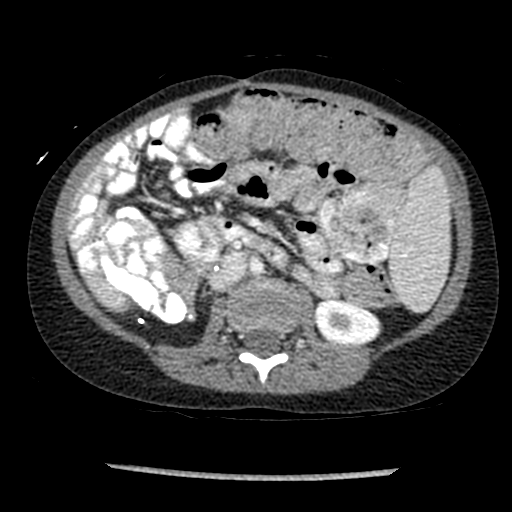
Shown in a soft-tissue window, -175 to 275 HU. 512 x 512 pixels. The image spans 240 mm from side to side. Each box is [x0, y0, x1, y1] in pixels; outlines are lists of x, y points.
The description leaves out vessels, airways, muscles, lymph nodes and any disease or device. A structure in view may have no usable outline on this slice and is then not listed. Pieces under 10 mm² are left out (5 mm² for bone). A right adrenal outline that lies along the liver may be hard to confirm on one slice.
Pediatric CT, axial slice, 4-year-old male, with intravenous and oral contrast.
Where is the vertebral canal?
Outline 265,330 270,330 275,333 279,340 279,347 274,353 270,355 260,356 252,352 246,346 245,339 252,332.
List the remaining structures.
Small bowel: outline 185,105 191,108 189,130 195,148 213,160 239,161 258,152 270,152 285,154 305,166 341,163 357,172 361,181 359,185 329,194 318,205 323,238 344,263 344,270 336,282 338,298 322,297 268,260 259,250 249,248 240,238 225,243 221,248 221,259 207,274 200,275 174,242 176,231 184,221 207,214 225,216 279,246 300,266 309,268 294,228 293,221 301,214 287,202 270,207 247,205 219,194 184,197 170,180 172,164 164,159 142,161 138,165 134,188 125,194 115,195 107,210 114,216 124,206 135,208 159,231 170,248 160,256 160,266 169,288 183,301 184,317 177,323 170,323 146,311 131,295 103,276 79,271 67,237 67,217 74,194 87,171 118,138 157,116
Liver: outline 88,276 100,278 120,291 127,298 128,307 125,310 118,312 112,311 104,306 84,281 84,279
Large bowel: outline 171,252 175,254 199,277 195,287 193,300 196,309 195,317 188,309 184,298 172,284 164,269 163,258 166,254; outline 254,88 312,95 375,112 413,134 425,147 429,160 407,178 386,258 378,264 385,270 400,304 370,305 342,295 342,277 353,266 373,263 352,260 333,248 322,224 321,207 327,198 364,184 358,169 339,160 304,163 291,153 277,149 264,149 226,159 209,155 199,148 193,132 194,118 201,111 225,106 237,93
Left kidney: outline 328,301 353,304 372,313 378,320 378,333 372,339 359,344 342,344 328,339 320,332 316,324 316,310 318,306
Spleen: outline 434,164 443,167 450,255 442,287 428,310 421,314 408,308 400,298 389,274 388,257 409,182
Bone: outline 244,352 253,354 260,359 267,359 273,355 281,353 286,354 288,358 284,362 278,363 273,366 268,371 265,379 262,382 257,369 251,363 243,362 239,358 239,356
Body surface (skin): outline 274,68 310,70 371,87 433,122 466,154 489,206 499,278 495,319 477,359 459,380 430,399 390,413 351,416 166,407 120,397 84,381 63,365 45,343 34,320 28,296 26,268 30,227 40,196 51,176 71,151 97,127 165,86 205,75 249,76